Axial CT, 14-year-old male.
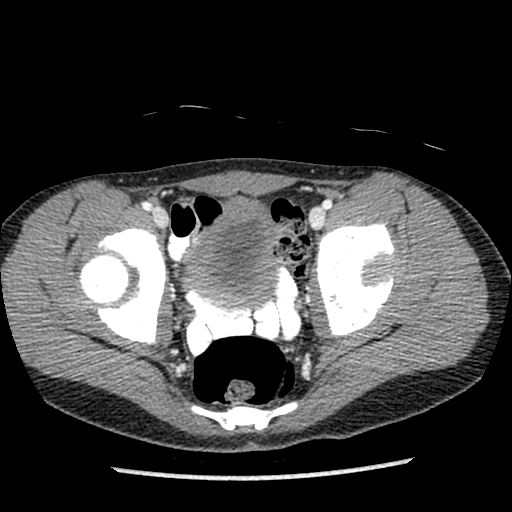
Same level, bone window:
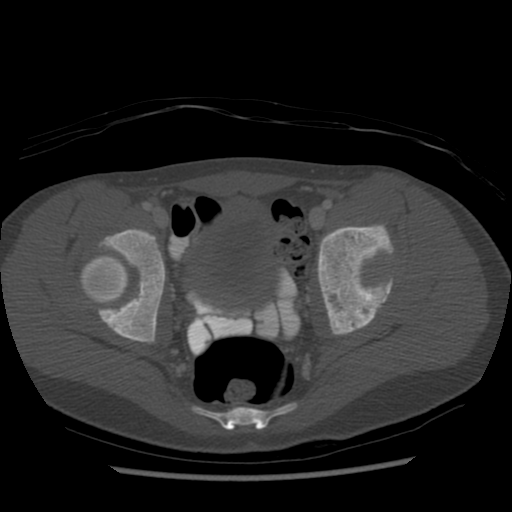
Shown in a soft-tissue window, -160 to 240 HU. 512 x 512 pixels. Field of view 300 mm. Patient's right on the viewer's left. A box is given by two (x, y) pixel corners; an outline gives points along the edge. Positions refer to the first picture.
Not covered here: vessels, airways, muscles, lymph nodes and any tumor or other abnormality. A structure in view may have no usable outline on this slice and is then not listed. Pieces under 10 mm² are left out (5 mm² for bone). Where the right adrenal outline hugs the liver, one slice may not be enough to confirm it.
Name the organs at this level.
Right femoral head, small intestine, urinary bladder, rectum and large intestine.
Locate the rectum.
Outline (233, 335) (262, 337) (289, 352) (296, 367) (296, 380) (287, 398) (267, 407) (238, 405) (224, 408) (203, 405) (194, 399) (188, 384) (193, 359) (214, 340).
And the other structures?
- Right femoral head: outline (103, 256) (111, 257) (122, 265) (126, 273) (126, 284) (122, 292) (114, 299) (108, 301) (97, 301) (92, 299) (84, 290) (81, 282) (81, 274) (88, 263)
- Small intestine: outline (199, 193) (214, 197) (220, 205) (220, 210) (207, 223) (194, 232) (181, 258) (174, 261) (170, 258) (166, 248) (170, 227) (170, 201) (173, 198) (190, 197); outline (284, 268) (298, 293) (295, 308) (299, 316) (300, 328) (292, 339) (282, 334) (275, 338) (254, 332) (223, 333) (211, 338) (198, 352) (193, 353) (190, 350) (186, 340) (186, 330) (195, 313) (191, 305) (191, 295) (203, 305) (223, 312) (246, 313) (259, 310) (275, 298) (280, 286) (281, 270)
- Urinary bladder: outline (235, 196) (255, 198) (264, 203) (277, 234) (275, 254) (279, 273) (275, 291) (266, 303) (249, 310) (229, 310) (206, 303) (190, 288) (183, 271) (184, 256) (191, 244) (221, 215) (221, 201)
- Large intestine: outline (275, 196) (284, 196) (292, 199) (303, 208) (306, 214) (312, 253) (306, 278) (302, 282) (294, 278) (279, 257) (281, 237) (270, 206) (271, 199)
- Other bones: outline (134, 228) (155, 236) (165, 269) (163, 292) (157, 309) (155, 339) (150, 343) (133, 341) (117, 334) (102, 321) (98, 313) (99, 309) (118, 309) (137, 296) (140, 279) (138, 269) (129, 264) (119, 252) (99, 244) (106, 236); outline (294, 402) (297, 405) (294, 409) (283, 414) (274, 415) (269, 419) (267, 425) (261, 429) (256, 429) (254, 424) (237, 424) (233, 429) (228, 430) (224, 428) (216, 419) (196, 413) (192, 409) (193, 406) (196, 406) (210, 412) (223, 413) (235, 407) (249, 407) (271, 412) (279, 407); outline (373, 224) (383, 224) (393, 251) (385, 253) (378, 250) (374, 258) (364, 259) (360, 268) (360, 283) (364, 287) (375, 287) (391, 278) (391, 289) (367, 325) (336, 335) (332, 333) (327, 311) (321, 302) (322, 292) (317, 276) (319, 244) (324, 236) (339, 227)
- Outer skin contour: outline (240, 157) (393, 168) (438, 188) (460, 203) (482, 226) (510, 266) (510, 298) (497, 339) (479, 378) (456, 397) (429, 411) (354, 437) (310, 441) (275, 451) (235, 455) (178, 451) (129, 439) (79, 421) (48, 403) (24, 364) (1, 299) (1, 222) (34, 194) (75, 178)